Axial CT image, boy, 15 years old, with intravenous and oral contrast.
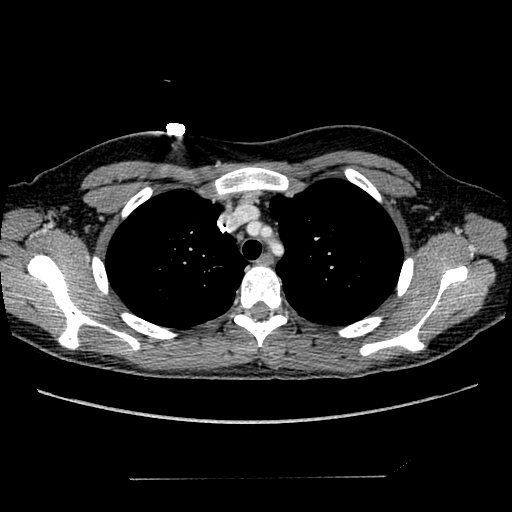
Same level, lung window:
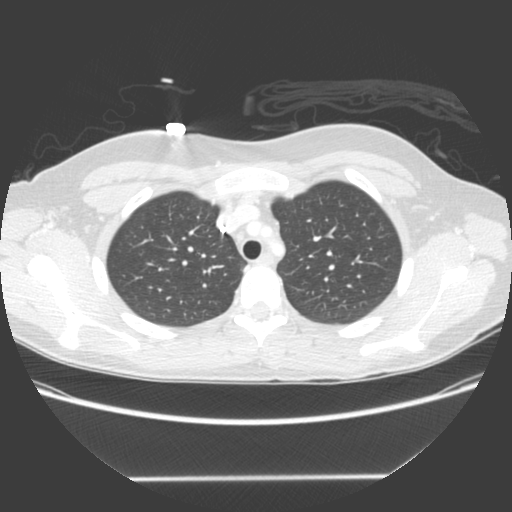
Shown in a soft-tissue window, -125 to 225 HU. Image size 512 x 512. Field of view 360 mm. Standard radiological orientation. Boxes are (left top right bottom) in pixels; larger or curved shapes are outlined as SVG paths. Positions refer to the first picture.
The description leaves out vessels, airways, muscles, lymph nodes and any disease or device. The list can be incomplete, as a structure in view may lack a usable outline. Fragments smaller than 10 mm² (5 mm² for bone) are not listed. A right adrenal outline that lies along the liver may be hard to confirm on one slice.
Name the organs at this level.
Vertebral canal, right lung, left lung and esophagus.
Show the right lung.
Outline M175 190L191 192L216 204L219 207L216 227L233 239L237 250L247 261L228 308L211 319L187 327L160 325L136 314L116 292L106 269L108 248L119 227L145 202Z.
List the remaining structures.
- Vertebral canal: outline M260 301L264 302L267 305L269 313L266 317L257 319L252 315L251 309L257 302Z
- Left lung: outline M325 180L347 182L369 195L390 219L401 244V266L392 290L371 311L350 323H320L301 315L287 299L280 276V261L286 252L280 236V200L291 199Z
- Esophagus: (260 252 274 266)
- Bone: outline M37 255L47 256L58 267L64 276L69 299L78 310L88 318L94 319L112 330L131 336L137 341L139 347L134 349L117 334L99 325L85 322L78 326L76 332L78 345L74 348L63 345L59 338L66 331L68 326L67 318L57 305L47 285L35 278L28 271V264Z; outline M94 258H97L103 264L104 267L107 281V291L105 292H103L97 286L94 279L92 269V262Z; outline M145 188H149L151 191V195L136 206L128 214L123 215L122 211L126 204L136 194Z; outline M125 313L140 318L174 335L170 338L162 339L142 333L134 329L124 320L122 315Z; outline M246 167H257L281 174L287 180V187L285 189L236 188L233 191L223 194L218 192L215 184L218 179L230 172Z; outline M237 315H246L253 322L260 323L267 322L271 317L280 315L286 319V322L274 328L267 334L260 346L258 345L256 337L251 332L234 321V318Z; outline M260 266L272 271L277 278L279 284L280 302L279 305L275 308H271L262 300H258L250 307L246 308L243 306L240 299L242 294V282L246 272L251 268Z; outline M371 317H376L380 320L375 327L364 334L353 337H347L340 334L342 330L352 324Z; outline M348 169H352L362 175L376 189L380 195V198L378 200L357 184L350 181L346 176V171Z; outline M460 266H464L466 268V278L459 282L456 281L454 284L451 283L445 288L441 293L435 308L419 327L417 339L423 345L421 349L411 350L397 344L380 348L366 355L361 353L360 349L366 344L392 339L409 331L426 314L434 303L439 291L441 278L445 272L448 269H453Z; outline M408 259H410L413 262L412 276L405 292L400 295L398 293V282L400 273L404 262Z
- Body surface (skin): outline M340 124L368 126L393 134L451 176L489 190L504 203L510 216V295L500 319L457 352L418 369L375 373L351 380L167 381L129 377L64 363L28 347L15 336L1 296L0 282L1 216L15 185L102 142L136 132L179 126L192 134L211 138L262 142L311 128Z